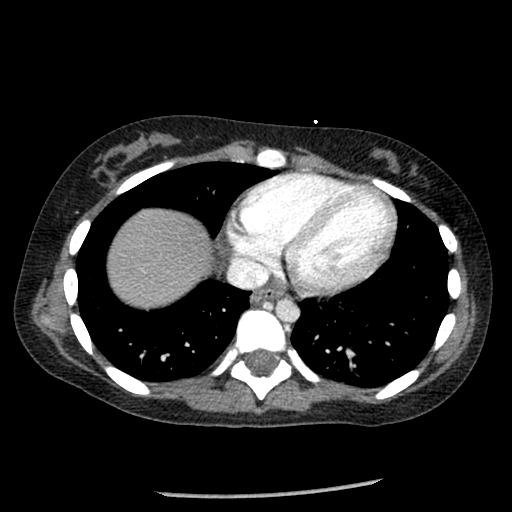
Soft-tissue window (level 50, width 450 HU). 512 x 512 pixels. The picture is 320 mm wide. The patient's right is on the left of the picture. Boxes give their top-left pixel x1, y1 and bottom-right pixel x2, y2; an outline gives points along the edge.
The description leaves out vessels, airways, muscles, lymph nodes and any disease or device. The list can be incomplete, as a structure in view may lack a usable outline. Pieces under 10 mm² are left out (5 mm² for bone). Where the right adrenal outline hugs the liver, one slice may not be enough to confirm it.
Axial CT image, 12 y, girl, IV and oral contrast given.
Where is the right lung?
Outline [206, 162, 246, 164, 272, 173, 236, 196, 215, 233, 200, 217, 185, 209, 146, 205, 135, 210, 119, 224, 109, 241, 103, 263, 105, 281, 111, 294, 123, 306, 147, 314, 171, 307, 207, 281, 227, 284, 247, 293, 248, 305, 239, 311, 229, 342, 203, 369, 194, 374, 182, 371, 171, 378, 142, 379, 117, 366, 94, 342, 80, 311, 76, 269, 78, 254, 93, 222, 118, 197, 159, 174] with a hole [143, 349, 148, 352, 141, 363, 137, 355] with a hole [165, 351, 170, 356, 162, 363, 159, 355]; 70.8 cm².
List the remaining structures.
Spinal canal: outline [257, 349, 269, 350, 273, 352, 278, 358, 277, 365, 274, 370, 268, 375, 254, 375, 246, 364, 247, 356]
Left lung: outline [397, 201, 411, 205, 430, 221, 445, 248, 447, 307, 433, 340, 410, 369, 374, 385, 362, 381, 355, 361, 358, 354, 352, 345, 340, 344, 334, 348, 347, 359, 344, 377, 335, 376, 328, 365, 316, 371, 292, 343, 292, 333, 302, 314, 302, 303, 312, 302, 330, 314, 335, 310, 344, 313, 354, 311, 354, 304, 345, 303, 344, 295, 368, 280, 390, 258, 398, 232]; 57.2 cm²
Heart: outline [292, 171, 315, 172, 367, 184, 385, 193, 393, 204, 396, 228, 389, 249, 377, 267, 359, 283, 332, 292, 301, 295, 275, 278, 265, 262, 238, 252, 230, 243, 231, 216, 241, 196, 268, 178]; 61.1 cm²
Esophagus: x1=260 y1=286 x2=280 y2=299
Right breast: outline [155, 130, 175, 134, 184, 138, 186, 141, 178, 145, 159, 146, 141, 152, 134, 158, 124, 172, 109, 185, 102, 185, 92, 177, 92, 166, 97, 156, 106, 147, 122, 138]; 8.7 cm²
Left breast: outline [376, 147, 386, 147, 394, 150, 420, 165, 429, 174, 432, 181, 431, 185, 428, 188, 419, 187, 408, 183, 390, 172, 369, 154, 369, 151]; 5.0 cm²
Liver: outline [147, 207, 181, 212, 200, 223, 211, 241, 216, 264, 201, 282, 181, 297, 157, 307, 140, 308, 124, 303, 114, 294, 108, 282, 106, 264, 121, 225]; 33.1 cm²
Bones: outline [69, 269, 72, 269, 75, 272, 77, 278, 77, 294, 72, 304, 68, 303, 63, 289, 63, 279, 66, 272]; outline [85, 220, 89, 222, 89, 228, 79, 248, 76, 252, 72, 254, 69, 251, 69, 243, 71, 237, 76, 228]; outline [72, 314, 77, 315, 81, 319, 87, 330, 91, 342, 91, 353, 83, 347, 73, 330, 70, 321, 70, 317]; outline [108, 367, 113, 367, 141, 382, 147, 388, 148, 392, 146, 394, 137, 394, 122, 387, 114, 381, 108, 374, 106, 371, 106, 368]; outline [166, 162, 171, 162, 171, 166, 148, 177, 129, 189, 117, 193, 119, 187, 133, 175, 148, 168]; x1=213 y1=349 x2=237 y2=374; outline [281, 360, 285, 361, 290, 366, 290, 374, 288, 377, 272, 387, 262, 399, 260, 399, 256, 395, 247, 383, 234, 377, 231, 374, 234, 365, 242, 361, 254, 377, 269, 377, 278, 366]; outline [251, 310, 266, 311, 278, 321, 284, 335, 284, 344, 282, 349, 272, 351, 259, 347, 251, 351, 241, 352, 239, 350, 236, 346, 238, 325, 242, 316]; outline [266, 150, 274, 150, 280, 153, 284, 159, 283, 164, 272, 167, 261, 165, 257, 159, 258, 155]; outline [288, 350, 295, 351, 303, 364, 316, 375, 318, 378, 317, 381, 307, 379, 301, 373, 292, 362, 288, 354]; outline [375, 179, 398, 188, 409, 198, 409, 200, 407, 201, 394, 197, 379, 188, 373, 182, 373, 180]; outline [411, 371, 417, 371, 418, 375, 409, 385, 389, 397, 381, 399, 376, 397, 376, 395, 380, 391, 394, 380]; outline [448, 314, 452, 314, 454, 316, 454, 325, 445, 341, 439, 347, 435, 348, 438, 330, 442, 321]; outline [440, 226, 445, 226, 454, 236, 456, 241, 455, 250, 451, 251, 445, 245, 440, 234]; outline [453, 269, 458, 273, 460, 279, 460, 292, 456, 297, 453, 297, 448, 290, 448, 275, 450, 271]
Skin surface: outline [176, 114, 375, 132, 411, 146, 453, 180, 471, 204, 483, 230, 491, 261, 493, 290, 481, 351, 466, 378, 443, 402, 413, 419, 378, 426, 346, 423, 285, 427, 180, 425, 121, 411, 53, 376, 36, 362, 18, 335, 13, 307, 26, 248, 46, 198, 74, 159, 105, 134, 138, 120]